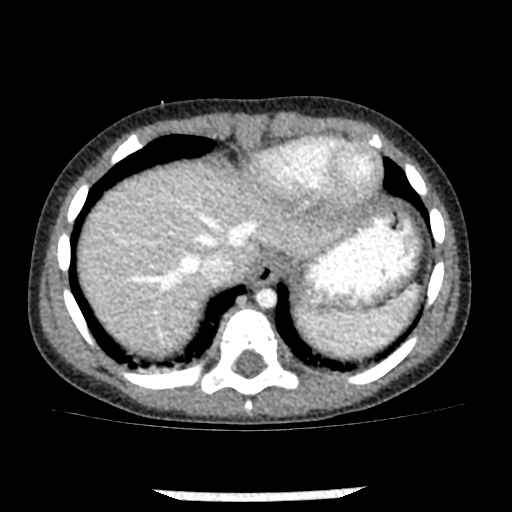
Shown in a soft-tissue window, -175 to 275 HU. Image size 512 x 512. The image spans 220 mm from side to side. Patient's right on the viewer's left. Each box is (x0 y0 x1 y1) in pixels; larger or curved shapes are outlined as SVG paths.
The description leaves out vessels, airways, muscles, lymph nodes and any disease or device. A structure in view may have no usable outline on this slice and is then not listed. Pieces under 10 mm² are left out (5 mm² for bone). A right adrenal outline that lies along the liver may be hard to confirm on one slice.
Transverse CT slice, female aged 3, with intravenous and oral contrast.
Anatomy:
Right lung at outline M74 281L82 299L86 304L88 312L90 314L89 317L83 311L74 292Z; outline M165 136H195L211 141L212 145L198 155H182L164 161H156L124 174L112 183L104 180L101 192L82 215L90 191L119 162L145 148L151 142Z; (214 289 239 306). The left lung is at (276 303 294 338); outline M386 160H390L403 173L407 183L418 199L419 206L407 197L391 191L386 186V168L384 164Z. Heart: outline M314 133L348 136L372 146L381 155V197L355 223L328 226L296 215L256 191L242 174L240 162L248 152L276 140Z. The esophagus is at outline M268 257L277 259L283 265V273L279 279L273 284L255 286L250 282V271L257 261Z. The liver is at outline M194 159L213 160L231 166L256 195L292 216L329 229L353 227L298 261L287 262L276 255H261L251 263L243 279L214 291L208 297L187 343L178 354L163 361L142 359L123 348L105 330L90 307L78 280V237L89 211L117 183L157 165Z. Spleen: outline M414 283H418L421 290L409 320L390 342L371 355L356 359H339L327 355L311 345L296 324L294 309L300 305L317 310H362L395 297Z. Stomach: outline M387 199L403 203L412 212L423 236L421 263L411 281L387 299L365 308L322 309L298 301L295 296L298 265L346 235Z. Bone at (57 234 69 269); (64 290 91 343); (67 185 87 221); (112 135 141 162); outline M194 366L200 367L199 377L194 383L190 385H181L162 389H152L142 387L133 383L125 377V374L128 373H163L166 371L185 370Z; outline M244 309L261 313L269 323L277 343V362L283 370L296 377L297 385L294 388L268 385L256 393H241L232 387H223L211 393L202 389L201 379L220 360V344L228 321L234 314Z with a hole M246 348H252L261 354L268 365L251 379H246L231 369L233 361Z; outline M412 338L415 339V343L410 351L396 365L382 376L373 381L363 384L352 383L349 381L351 377L360 374L382 362Z; (369 135 381 147); (406 165 426 194); (428 262 443 303); (430 209 445 242). Body surface (skin): outline M280 96H323L370 108L407 129L445 174L463 215L471 274L467 320L448 358L424 380L379 405L325 420L273 425H220L149 419L104 403L66 381L40 353L28 316L29 271L38 221L47 196L66 165L103 130L151 106L206 98Z.